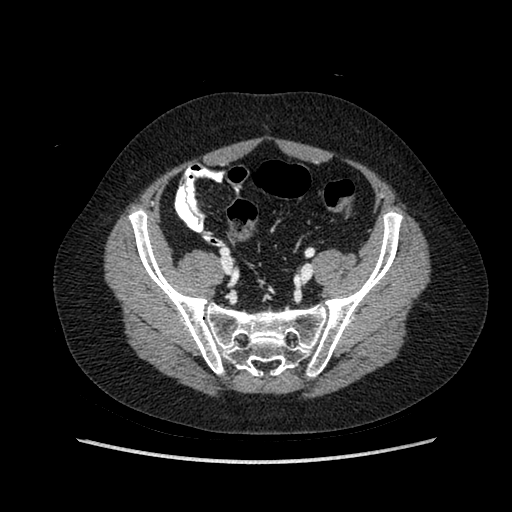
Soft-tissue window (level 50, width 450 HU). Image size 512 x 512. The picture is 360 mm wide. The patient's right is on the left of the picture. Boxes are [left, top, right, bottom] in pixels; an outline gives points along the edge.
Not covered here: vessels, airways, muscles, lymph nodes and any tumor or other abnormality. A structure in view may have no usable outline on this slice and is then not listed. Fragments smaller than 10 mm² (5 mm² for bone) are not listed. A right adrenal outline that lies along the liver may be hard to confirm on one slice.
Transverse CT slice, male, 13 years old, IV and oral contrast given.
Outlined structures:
| Label | Position |
|---|---|
| Small intestine | outline 190,162 196,162 216,169 226,169 234,165 241,165 249,172 238,194 235,193 227,181 220,183 210,177 200,176 194,182 195,204 206,216 203,227 224,238 227,242 225,246 214,246 207,243 184,222 174,209 174,197 181,174 |
| Large intestine | [224, 197, 260, 241]; [251, 157, 314, 200]; [321, 176, 356, 212] |
| Skeleton | outline 138,210 147,217 152,252 166,281 182,295 206,300 202,319 208,329 211,328 208,306 213,305 247,315 323,307 325,321 316,341 308,349 308,357 299,361 298,366 287,367 275,375 273,372 281,364 280,359 252,359 250,363 257,371 257,375 253,375 227,360 224,349 212,333 223,370 220,373 214,371 176,305 142,263 129,218 with a hole 289,331 298,337 295,347 288,346 283,339 with a hole 240,333 249,340 244,348 234,340; outline 390,212 401,216 397,247 391,265 354,308 351,314 352,317 341,333 323,368 315,375 308,375 308,366 320,344 329,317 329,308 326,301 348,297 359,291 368,280 380,254 384,233 384,216 |
| Outer skin contour | outline 220,92 318,92 336,96 383,122 427,169 475,241 488,288 485,321 471,352 452,378 435,392 395,415 351,429 295,435 217,433 131,409 100,389 75,362 62,332 53,291 56,255 66,233 111,164 143,128 184,102 |